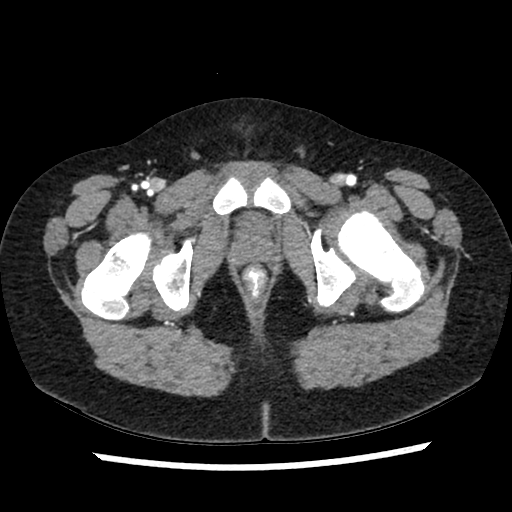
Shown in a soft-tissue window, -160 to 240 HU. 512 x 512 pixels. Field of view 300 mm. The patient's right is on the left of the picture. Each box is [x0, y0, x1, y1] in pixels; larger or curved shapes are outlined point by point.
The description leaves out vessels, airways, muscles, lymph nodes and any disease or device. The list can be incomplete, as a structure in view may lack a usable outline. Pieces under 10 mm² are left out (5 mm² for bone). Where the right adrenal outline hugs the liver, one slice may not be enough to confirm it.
Axial CT image, boy, 10 years old, with intravenous contrast.
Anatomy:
- Bladder: outline 247,212 256,212 264,215 267,218 270,225 270,233 267,237 260,235 240,236 234,231 233,226 236,217 240,214
- Rectum: outline 252,263 262,264 265,267 268,275 268,283 263,297 262,306 257,311 253,311 250,307 241,277 241,272 243,268 248,264
- Prostate gland: outline 249,237 262,238 267,240 271,244 272,253 266,261 240,263 234,258 234,249 237,242 243,238
- Upper right femur: outline 140,232 147,234 151,241 145,265 125,293 125,300 129,306 126,315 122,319 113,320 94,313 86,307 82,300 82,289 86,277 103,260 112,246
- Upper left femur: outline 361,210 371,212 380,220 421,274 423,294 402,311 389,312 380,302 395,293 394,286 365,271 337,244 337,234 344,221
- Remaining bones: outline 187,240 190,241 192,248 188,284 189,299 184,308 174,310 166,304 158,291 153,279 153,270 164,257 178,253; outline 231,178 237,180 245,191 247,196 246,204 236,207 228,213 219,214 213,207 213,201 219,191; outline 267,178 269,178 282,189 288,197 290,201 290,207 286,212 276,213 266,207 254,204 254,194 261,183; outline 317,230 320,230 320,243 322,249 327,252 332,248 335,254 349,267 355,276 355,279 335,301 328,306 321,305 317,300 318,280 310,246 314,233
- Body surface (skin): outline 243,97 264,98 313,110 360,134 427,150 462,169 486,193 510,232 510,298 485,367 468,390 403,423 342,439 311,443 190,445 140,437 102,425 53,400 37,386 22,358 1,297 1,229 20,197 43,173 65,159 125,142 187,108